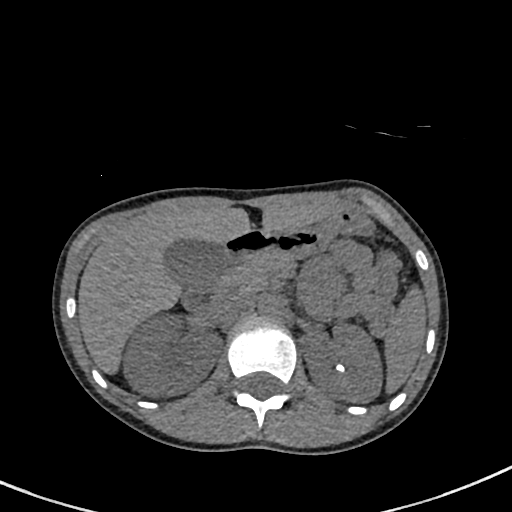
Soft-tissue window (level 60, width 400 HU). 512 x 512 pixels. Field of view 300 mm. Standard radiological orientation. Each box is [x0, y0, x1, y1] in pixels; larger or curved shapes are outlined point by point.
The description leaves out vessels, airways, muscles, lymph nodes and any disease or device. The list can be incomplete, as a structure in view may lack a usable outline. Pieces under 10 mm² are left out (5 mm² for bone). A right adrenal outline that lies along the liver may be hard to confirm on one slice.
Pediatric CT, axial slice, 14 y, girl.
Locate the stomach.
Outline 342,209 353,209 368,216 373,222 372,232 367,235 338,237 321,252 303,259 289,259 275,254 264,235 265,231 281,231 317,224.
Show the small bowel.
Outline 339,239 359,241 374,252 373,265 378,271 377,287 374,308 367,320 355,313 340,321 323,323 307,315 298,306 295,293 303,261 320,255.
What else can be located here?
- Vertebral canal: outline 256,371 268,372 276,378 277,388 276,391 270,397 259,399 250,395 246,391 245,380 249,374
- Liver: outline 223,208 243,209 250,227 223,240 181,235 169,238 160,250 159,265 168,279 181,288 176,303 145,318 132,330 114,374 100,369 85,343 78,310 80,281 97,246 119,225 142,214; outline 336,203 340,204 340,206 332,212 318,220 304,225 269,229 264,227 262,224 262,212 269,208
- Gallbladder: outline 176,237 200,238 223,244 226,251 225,259 210,281 200,285 188,285 173,280 166,273 162,265 162,252 166,244
- Spleen: outline 413,287 421,291 425,301 425,337 413,369 397,390 388,393 385,388 387,379 385,338 402,301
- Pancreas: outline 262,256 276,257 294,262 297,265 296,275 291,281 267,277 251,281 238,288 226,288 222,285 223,278 230,271 253,258
- Duodenum: outline 252,229 261,231 271,253 254,255 232,267 222,276 220,280 221,292 214,301 203,309 197,311 187,310 182,305 182,295 189,287 206,286 215,279 228,257 228,249 225,240
- Large bowel: outline 380,246 387,246 396,251 403,263 403,269 398,281 397,295 393,302 395,310 382,339 374,336 368,329 368,324 377,304 380,278 380,269 377,265 377,252
- Right kidney: outline 163,313 180,314 191,326 214,329 221,338 222,348 211,371 196,387 181,395 151,397 130,386 122,369 122,359 133,332 148,318
- Left kidney: outline 338,323 353,324 365,331 379,352 382,365 381,389 377,397 367,403 347,403 334,399 318,389 310,377 298,342 299,337 313,330 323,330 331,337 334,326
- Bone: [67, 299, 74, 316]; [92, 370, 106, 387]; [138, 402, 156, 408]; outline 259,328 280,330 292,341 295,349 295,364 287,382 265,370 253,371 239,377 232,371 228,359 228,352 232,342 244,332 252,332; outline 241,393 249,394 253,398 261,402 275,395 285,395 287,397 279,408 268,409 264,413 263,420 260,426 258,424 255,412 250,407 241,406 237,402 237,394; [349, 407, 365, 414]; [390, 393, 405, 409]; [416, 251, 427, 269]; [426, 330, 434, 352]
- Body surface (skin): outline 340,179 367,182 393,198 428,237 443,271 449,318 445,351 425,396 401,423 364,445 324,455 266,449 196,451 167,445 140,433 108,412 84,389 58,343 52,314 52,291 60,254 72,233 88,217 120,200 162,189 193,186 271,188